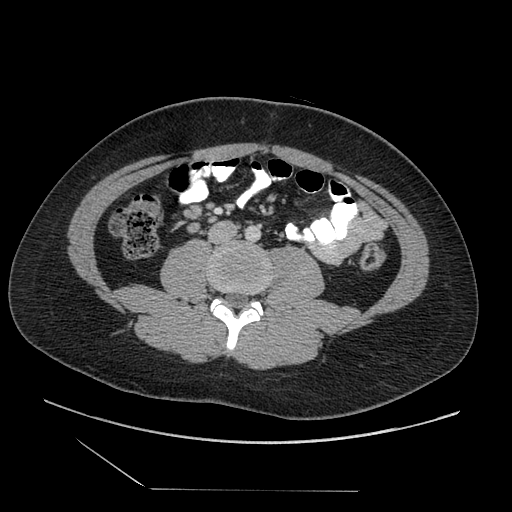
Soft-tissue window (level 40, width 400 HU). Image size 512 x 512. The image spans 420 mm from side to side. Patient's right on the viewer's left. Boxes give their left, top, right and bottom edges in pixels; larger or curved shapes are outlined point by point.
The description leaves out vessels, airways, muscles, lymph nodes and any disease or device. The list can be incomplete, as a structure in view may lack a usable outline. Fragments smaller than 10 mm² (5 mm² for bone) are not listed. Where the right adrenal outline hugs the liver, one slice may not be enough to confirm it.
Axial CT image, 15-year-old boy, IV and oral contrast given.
Structures:
[{"structure": "small intestine", "location": ["outline (234, 158) (239, 158) (241, 161) (225, 181) (217, 183) (209, 175) (205, 175) (202, 178) (201, 180) (207, 191) (207, 195) (204, 199) (191, 203) (182, 203) (179, 201) (178, 196) (167, 185) (167, 174) (174, 165) (190, 160) (219, 161)", "outline (272, 156) (278, 156) (300, 168) (322, 173) (326, 180) (325, 186) (317, 192) (309, 193) (298, 190) (291, 179) (286, 179) (267, 188) (254, 197) (242, 211) (239, 210) (234, 205) (233, 200) (254, 178) (254, 174) (248, 164) (249, 158) (268, 159)", "outline (333, 180) (344, 184) (362, 204) (387, 223) (382, 238) (363, 242) (337, 265) (324, 262) (305, 243) (290, 241) (285, 235) (288, 222) (303, 224) (321, 218) (330, 211) (334, 201) (327, 186)"], "area": "57.2 cm²"},
{"structure": "large intestine", "location": ["outline (138, 192) (151, 192) (161, 201) (162, 210) (157, 228) (161, 246) (150, 257) (129, 260) (123, 253) (125, 241) (122, 238) (113, 236) (108, 231) (107, 224) (115, 208) (119, 205) (125, 205)", "left=360, top=243, right=385, bottom=271"], "area": "22.5 cm²"},
{"structure": "bones", "location": ["outline (216, 299) (220, 301) (218, 304) (225, 306) (235, 318) (238, 318) (244, 311) (251, 308) (251, 304) (253, 302) (258, 302) (261, 306) (262, 314) (259, 317) (260, 318) (257, 321) (251, 321) (241, 327) (237, 335) (235, 345) (232, 349) (230, 349) (227, 346) (227, 339) (229, 334) (228, 327) (221, 319) (214, 315) (210, 307) (212, 302)"]},
{"structure": "skin surface", "location": ["outline (211, 96) (297, 102) (338, 114) (387, 140) (426, 176) (457, 223) (477, 287) (475, 334) (467, 353) (451, 371) (423, 389) (367, 413) (328, 421) (296, 421) (218, 403) (172, 401) (120, 391) (61, 365) (24, 338) (10, 310) (10, 271) (28, 225) (55, 184) (95, 144) (125, 123) (163, 106)"]}]